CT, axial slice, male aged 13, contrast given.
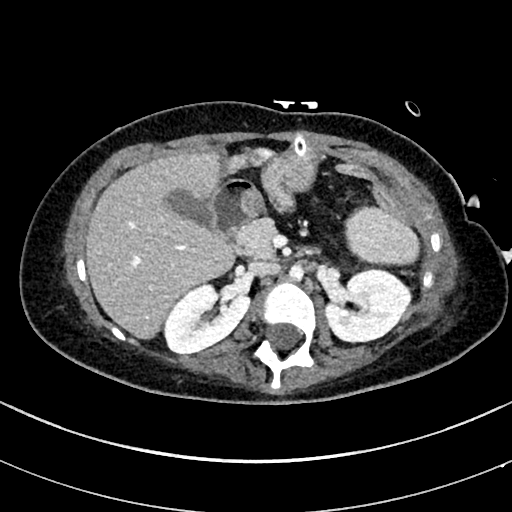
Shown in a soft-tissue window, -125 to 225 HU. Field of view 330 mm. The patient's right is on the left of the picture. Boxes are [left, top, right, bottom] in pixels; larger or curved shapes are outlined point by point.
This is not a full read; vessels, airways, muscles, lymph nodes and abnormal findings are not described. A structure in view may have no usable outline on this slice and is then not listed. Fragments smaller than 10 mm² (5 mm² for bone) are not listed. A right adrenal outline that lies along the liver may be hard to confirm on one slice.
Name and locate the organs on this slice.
- Liver: outline 200,153 215,154 221,159 211,194 204,197 189,185 176,183 164,187 157,199 170,216 207,230 228,244 234,252 234,260 223,273 187,289 169,308 155,334 141,338 120,325 94,292 86,257 90,223 105,191 130,170 154,160; 69.8 cm²
- Gallbladder: [160, 185, 213, 228]; 6.4 cm²
- Right kidney: outline 206,284 212,286 217,293 217,298 211,308 203,311 199,316 202,322 210,322 238,296 247,296 250,299 245,313 236,326 215,343 187,353 172,351 165,338 165,325 172,308 189,291; 14.5 cm²
- Duodenum: [212, 179, 253, 238]; 7.1 cm²
- Small intestine: outline 256,147 267,148 275,152 275,154 269,157 259,166 241,167 233,173 228,173 225,176 220,177 225,166 226,158 229,156 242,154; outline 336,164 354,164 361,166 369,170 375,176 376,179 365,179 342,173 335,168; 5.1 cm²
- Pancreas: [236, 217, 278, 258]; 5.5 cm²
- Stomach: [244, 189, 263, 213]; outline 296,140 304,140 314,148 318,166 310,187 305,191 294,194 296,209 292,213 285,214 277,210 266,195 261,181 261,172 270,159 283,152; 13.3 cm²
- Left kidney: outline 372,269 383,270 397,278 408,290 410,300 399,319 382,335 364,341 346,341 331,329 326,317 326,306 331,303 354,313 365,309 366,302 351,295 347,290 347,284 356,274; 16.3 cm²
- Spleen: outline 363,207 374,207 385,212 402,222 416,235 419,242 419,253 412,263 397,265 373,263 354,254 346,242 345,223 354,211; 13.9 cm²
- Bones: [78, 260, 85, 279]; [112, 328, 124, 339]; outline 286,283 298,288 311,301 315,324 309,341 308,354 313,362 310,366 291,365 283,368 279,373 279,386 274,388 272,387 274,373 256,355 256,351 264,341 267,341 271,350 282,362 293,355 306,341 304,331 290,321 273,323 265,317 268,296 274,288; [424, 275, 431, 285]; [432, 234, 439, 250]
- Skin surface: outline 217,100 259,105 284,115 324,111 354,114 391,128 425,150 457,183 460,190 458,200 467,218 480,224 499,247 510,288 510,304 498,326 452,363 417,379 340,399 287,405 221,403 149,393 90,371 53,349 28,321 19,286 24,240 42,198 75,158 120,126 161,110